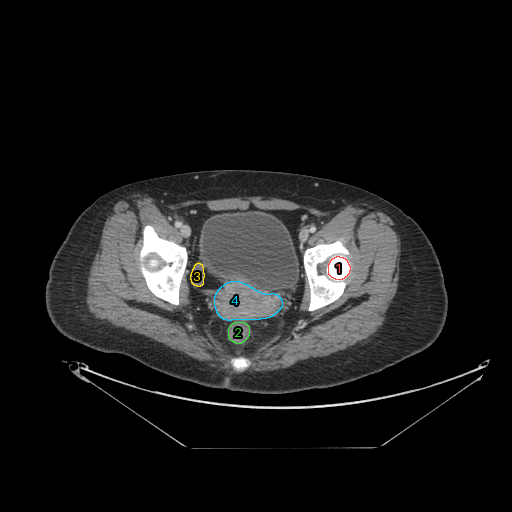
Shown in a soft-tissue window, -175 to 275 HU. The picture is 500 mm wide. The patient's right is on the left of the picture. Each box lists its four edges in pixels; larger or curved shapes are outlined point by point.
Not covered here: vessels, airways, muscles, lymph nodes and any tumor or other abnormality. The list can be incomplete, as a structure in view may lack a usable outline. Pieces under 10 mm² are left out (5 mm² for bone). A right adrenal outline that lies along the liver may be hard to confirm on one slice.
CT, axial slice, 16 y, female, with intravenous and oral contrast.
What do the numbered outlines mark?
1: left femoral head
2: rectum
3: gonad (ovary)
4: uterus and cervix
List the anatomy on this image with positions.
Gonad (ovary): left=190, top=262, right=204, bottom=286
Urinary bladder: outline (252, 211) (270, 214) (287, 229) (298, 265) (298, 280) (292, 288) (263, 291) (243, 280) (216, 275) (204, 264) (200, 237) (206, 220) (219, 214)
Uterus and cervix: left=214, top=281, right=282, bottom=320
Rectum: left=228, top=322, right=249, bottom=343
Left femoral head: left=328, top=256, right=350, bottom=279
Other bones: outline (148, 225) (154, 229) (160, 238) (172, 241) (185, 248) (187, 260) (179, 286) (179, 302) (177, 304) (173, 304) (158, 297) (147, 286) (142, 268) (149, 272) (157, 272) (173, 264) (172, 261) (166, 261) (157, 252) (151, 251) (143, 256) (140, 254) (143, 246) (143, 231); left=231, top=357, right=249, bottom=371; outline (336, 241) (341, 242) (348, 252) (340, 255) (335, 253) (330, 254) (316, 265) (316, 273) (318, 276) (324, 276) (328, 281) (334, 284) (343, 282) (345, 284) (343, 293) (332, 302) (320, 308) (310, 310) (308, 308) (310, 303) (310, 287) (304, 267) (304, 254) (306, 250) (317, 245) (331, 244)
Skin surface: outline (202, 170) (266, 170) (326, 178) (356, 186) (396, 206) (421, 228) (439, 261) (447, 294) (447, 314) (439, 335) (425, 349) (370, 375) (331, 387) (272, 395) (219, 389) (179, 379) (126, 355) (98, 351) (62, 334) (48, 315) (46, 284) (52, 261) (80, 214) (102, 195) (126, 184)